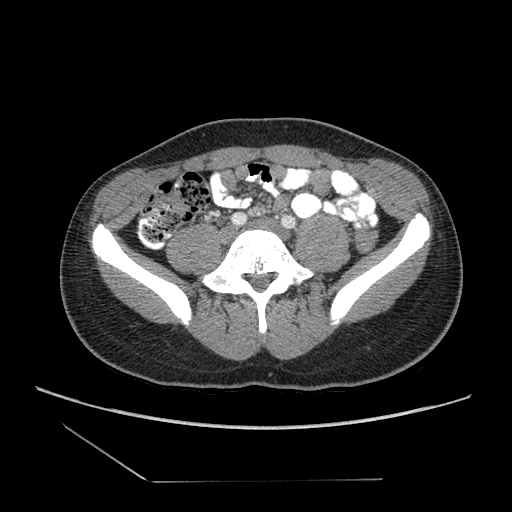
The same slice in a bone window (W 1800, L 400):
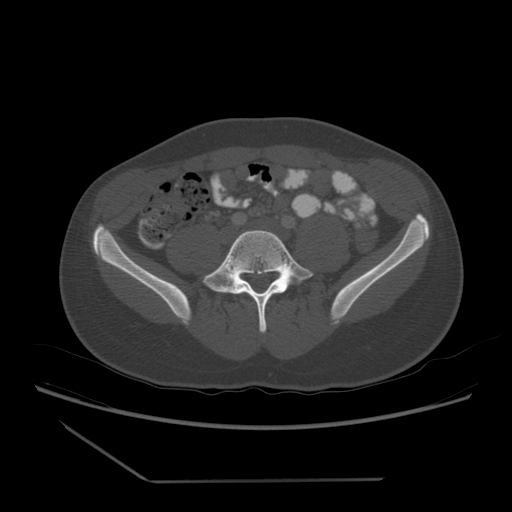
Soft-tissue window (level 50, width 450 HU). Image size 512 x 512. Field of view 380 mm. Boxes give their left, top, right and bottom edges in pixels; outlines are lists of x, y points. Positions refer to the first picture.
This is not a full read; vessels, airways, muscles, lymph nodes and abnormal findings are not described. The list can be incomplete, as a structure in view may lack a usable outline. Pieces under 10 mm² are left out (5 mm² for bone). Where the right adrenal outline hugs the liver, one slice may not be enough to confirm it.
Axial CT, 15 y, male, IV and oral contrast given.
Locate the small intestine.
Outline (256, 161) (299, 169) (341, 170) (353, 177) (377, 204) (379, 221) (372, 227) (352, 229) (333, 213) (318, 212) (299, 218) (288, 208) (274, 209) (275, 196) (248, 181) (237, 184) (237, 194) (252, 198) (249, 207) (234, 210) (217, 206) (206, 172); 37.3 cm².
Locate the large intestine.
Outline (188, 171) (195, 171) (206, 180) (212, 196) (210, 205) (181, 226) (160, 249) (147, 248) (137, 234) (138, 216) (143, 204) (158, 184); left=354, top=229, right=378, bottom=255; 23.2 cm².
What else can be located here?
- Bones: outline (100, 224) (109, 231) (128, 257) (154, 275) (171, 282) (185, 294) (190, 308) (190, 318) (186, 324) (153, 290) (124, 271) (104, 261) (95, 253) (92, 244) (93, 233); outline (259, 229) (274, 235) (295, 261) (313, 274) (300, 281) (293, 277) (283, 292) (271, 295) (265, 307) (266, 329) (263, 333) (259, 330) (256, 303) (250, 295) (245, 292) (240, 294) (218, 292) (203, 282) (204, 276) (219, 266) (231, 245) (242, 234) (253, 233) with a hole (254, 270) (259, 274) (276, 271) (278, 276) (264, 291) (257, 292) (240, 276) (244, 272) (252, 273); outline (418, 213) (425, 218) (429, 226) (429, 236) (422, 246) (373, 283) (358, 297) (339, 321) (333, 323) (331, 307) (337, 293) (346, 284) (389, 255) (398, 245) (409, 223)
- Skin surface: outline (232, 118) (305, 118) (325, 122) (404, 156) (433, 181) (455, 228) (463, 279) (459, 304) (451, 324) (440, 341) (419, 362) (391, 377) (359, 387) (315, 391) (262, 386) (176, 388) (124, 375) (101, 361) (83, 344) (68, 319) (60, 290) (62, 249) (80, 199) (100, 176) (119, 164) (185, 130)